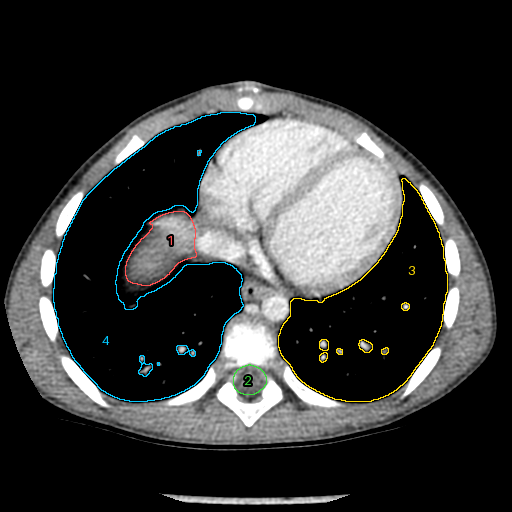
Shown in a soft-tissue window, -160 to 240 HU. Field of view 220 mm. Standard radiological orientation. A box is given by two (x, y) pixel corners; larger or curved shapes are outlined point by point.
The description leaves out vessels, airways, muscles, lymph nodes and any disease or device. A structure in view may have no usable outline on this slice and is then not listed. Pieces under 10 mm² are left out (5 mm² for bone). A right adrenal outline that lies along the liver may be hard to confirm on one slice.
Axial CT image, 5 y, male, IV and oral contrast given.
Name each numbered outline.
1: liver
2: spinal canal
3: left lung
4: right lung
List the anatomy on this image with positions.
The spinal canal is at (233, 364)-(266, 394). Right lung at outline (220, 112) (253, 114) (255, 122) (224, 141) (209, 159) (199, 181) (197, 205) (193, 212) (182, 205) (175, 205) (154, 213) (143, 223) (119, 262) (116, 292) (124, 307) (132, 309) (140, 296) (168, 282) (184, 265) (225, 262) (241, 274) (239, 294) (243, 306) (225, 323) (219, 351) (194, 385) (161, 399) (119, 399) (101, 390) (83, 371) (72, 357) (58, 326) (53, 288) (64, 235) (82, 200) (114, 168) (165, 130). Left lung at outline (402, 178) (410, 182) (421, 196) (443, 246) (447, 292) (441, 326) (431, 348) (396, 390) (371, 401) (334, 399) (309, 387) (296, 376) (280, 353) (278, 335) (290, 315) (293, 298) (321, 302) (359, 280) (378, 261) (398, 229) (404, 200). Heart: outline (280, 117) (318, 123) (342, 134) (384, 160) (395, 172) (401, 189) (399, 218) (381, 254) (351, 282) (318, 296) (282, 289) (259, 276) (245, 244) (208, 220) (200, 205) (200, 186) (216, 152) (245, 130). The esophagus is at (241, 278)-(268, 301). The liver is at outline (173, 211) (184, 211) (190, 216) (195, 228) (196, 256) (179, 262) (164, 278) (150, 285) (128, 281) (125, 275) (126, 261) (135, 245) (152, 227) (149, 222) (162, 214). Skeleton: (39, 298)-(57, 339); (40, 250)-(55, 285); (56, 193)-(81, 235); outline (65, 357) (70, 359) (95, 386) (105, 405) (102, 405) (94, 401) (68, 375) (62, 364) (62, 359); (116, 135)-(143, 161); outline (211, 368) (213, 369) (213, 372) (215, 374) (214, 381) (201, 396) (194, 400) (179, 404) (170, 403) (172, 400) (200, 383) (205, 378); outline (270, 380) (274, 382) (281, 390) (281, 398) (267, 409) (250, 426) (247, 426) (240, 417) (232, 409) (224, 404) (217, 396) (219, 390) (225, 384) (229, 383) (234, 388) (236, 392) (236, 398) (239, 401) (248, 404) (257, 403) (263, 399) (263, 390); (225, 326)-(273, 365); (238, 99)-(253, 109); outline (286, 367) (289, 368) (294, 377) (301, 384) (332, 401) (334, 404) (330, 406) (323, 406) (310, 403) (299, 397) (284, 378) (284, 371); (356, 133)-(383, 157); outline (434, 349) (439, 350) (439, 356) (434, 366) (409, 393) (405, 394) (412, 376) (428, 354); (420, 185)-(443, 223); (444, 288)-(459, 326); (445, 240)-(460, 275). Outer skin contour: outline (238, 81) (258, 82) (308, 94) (359, 114) (414, 155) (459, 209) (489, 271) (496, 328) (484, 360) (441, 398) (386, 425) (332, 439) (279, 445) (196, 445) (153, 439) (78, 417) (54, 405) (36, 386) (21, 357) (2, 301) (14, 262) (33, 227) (82, 164) (136, 118) (191, 92).